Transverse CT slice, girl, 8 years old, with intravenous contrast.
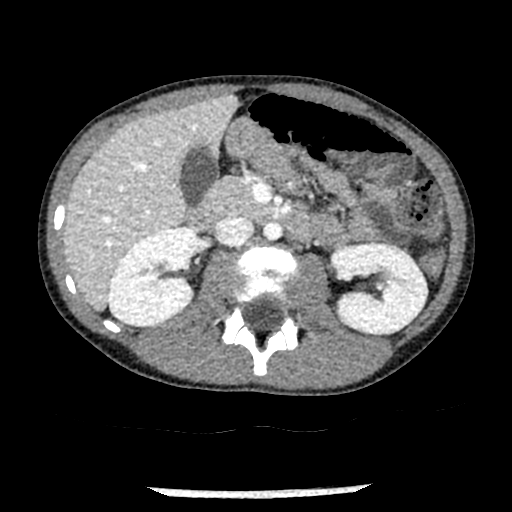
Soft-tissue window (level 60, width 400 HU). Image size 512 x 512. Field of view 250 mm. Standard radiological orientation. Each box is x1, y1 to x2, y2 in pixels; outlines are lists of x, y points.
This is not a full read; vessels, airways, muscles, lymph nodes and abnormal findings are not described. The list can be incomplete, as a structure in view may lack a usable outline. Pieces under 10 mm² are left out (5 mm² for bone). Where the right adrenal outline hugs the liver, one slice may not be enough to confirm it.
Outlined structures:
Spinal canal at x1=242 y1=301 x2=284 y2=331. The liver is at outline [228, 95, 236, 96, 238, 102, 225, 126, 218, 155, 202, 140, 193, 143, 183, 155, 178, 176, 184, 205, 181, 222, 134, 241, 111, 272, 105, 306, 99, 311, 92, 309, 72, 275, 64, 249, 66, 211, 76, 176, 90, 157, 122, 126, 147, 116]. Gallbladder at x1=180 y1=143 x2=219 y2=207. Pancreas: outline [224, 177, 237, 177, 251, 180, 253, 184, 250, 190, 255, 200, 259, 204, 273, 202, 273, 215, 270, 221, 262, 225, 244, 215, 223, 217, 223, 214, 216, 209, 214, 199, 206, 194, 221, 178]. The duodenum is at x1=186 y1=198 x2=220 y2=232; x1=279 y1=210 x2=310 y2=241. The small intestine is at outline [262, 92, 278, 92, 357, 113, 385, 127, 411, 149, 415, 156, 415, 170, 404, 184, 394, 188, 389, 206, 393, 226, 413, 240, 411, 251, 379, 240, 325, 249, 319, 239, 313, 238, 310, 216, 292, 204, 296, 200, 303, 201, 314, 212, 329, 212, 346, 227, 352, 214, 348, 203, 322, 187, 299, 159, 293, 162, 293, 167, 306, 187, 302, 196, 281, 192, 245, 161, 233, 159, 227, 153, 227, 128, 247, 112, 250, 100]. The large intestine is at outline [428, 178, 436, 180, 439, 184, 444, 203, 444, 226, 441, 236, 436, 242, 430, 242, 399, 229, 394, 224, 391, 214, 391, 204, 398, 188, 406, 187, 418, 180]; x1=419 y1=247 x2=445 y2=281. Right kidney at outline [182, 227, 194, 231, 197, 241, 168, 260, 158, 270, 157, 278, 185, 279, 193, 289, 192, 300, 177, 314, 156, 325, 137, 327, 117, 319, 110, 310, 108, 293, 114, 271, 124, 254, 138, 241, 152, 234]. Left kidney at outline [363, 243, 383, 243, 401, 249, 418, 266, 427, 284, 427, 298, 418, 315, 404, 328, 388, 335, 372, 335, 356, 330, 343, 323, 337, 314, 337, 301, 343, 294, 364, 292, 379, 301, 383, 290, 394, 278, 394, 274, 385, 268, 345, 272, 333, 266, 331, 254, 334, 250]. Skeleton: x1=53 y1=205 x2=64 y2=229; x1=65 y1=275 x2=76 y2=293; x1=103 y1=320 x2=119 y2=332; outline [236, 308, 240, 312, 244, 322, 243, 324, 253, 335, 255, 346, 260, 352, 266, 349, 268, 340, 281, 330, 281, 327, 288, 318, 296, 326, 297, 345, 293, 349, 286, 348, 284, 350, 276, 350, 273, 352, 265, 363, 266, 372, 263, 375, 257, 375, 254, 373, 253, 357, 246, 347, 241, 344, 227, 344, 222, 338, 226, 329, 226, 319, 232, 315]; x1=237 y1=246 x2=296 y2=301. Outer skin contour: outline [235, 74, 301, 76, 355, 90, 396, 112, 430, 138, 449, 159, 463, 184, 474, 230, 473, 264, 463, 298, 447, 324, 424, 349, 370, 385, 331, 395, 280, 395, 193, 389, 156, 381, 126, 369, 83, 338, 59, 313, 46, 289, 37, 246, 40, 206, 50, 174, 75, 135, 105, 110, 152, 88, 192, 78].